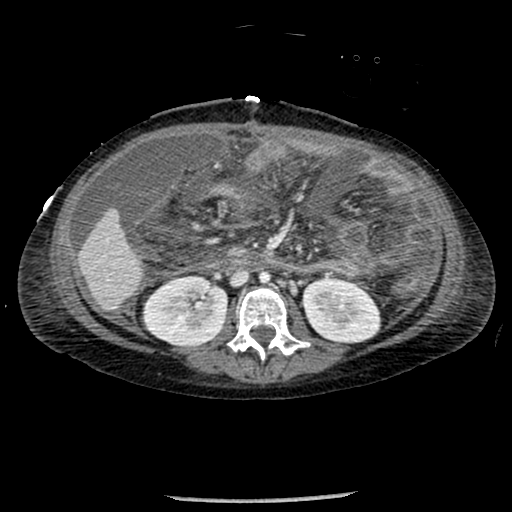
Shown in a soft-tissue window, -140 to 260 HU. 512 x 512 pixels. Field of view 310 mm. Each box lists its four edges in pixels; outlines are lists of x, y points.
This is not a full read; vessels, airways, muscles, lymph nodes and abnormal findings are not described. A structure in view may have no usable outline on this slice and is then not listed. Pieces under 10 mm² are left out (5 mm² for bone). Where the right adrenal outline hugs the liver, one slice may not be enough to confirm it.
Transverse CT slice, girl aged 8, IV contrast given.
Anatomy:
Liver at outline (109, 208) (118, 210) (123, 235) (131, 250) (141, 261) (143, 273) (137, 288) (128, 298) (110, 310) (103, 310) (84, 280) (78, 264) (78, 251) (102, 214). Duodenum: left=189, top=256, right=299, bottom=273. The right kidney is at outline (190, 275) (201, 276) (225, 291) (226, 312) (221, 329) (211, 340) (196, 346) (179, 346) (160, 339) (146, 328) (143, 309) (148, 298) (161, 285). The left kidney is at outline (322, 278) (336, 278) (351, 282) (359, 286) (372, 299) (380, 313) (379, 329) (372, 337) (356, 343) (340, 342) (322, 336) (312, 327) (306, 315) (303, 293) (309, 283). Bones at outline (260, 288) (270, 289) (279, 296) (284, 304) (288, 332) (296, 340) (308, 342) (308, 346) (298, 347) (290, 354) (284, 354) (277, 346) (270, 348) (269, 345) (275, 337) (276, 330) (271, 324) (263, 322) (253, 325) (248, 332) (263, 349) (265, 354) (263, 359) (259, 352) (250, 345) (243, 351) (239, 349) (235, 351) (228, 345) (238, 333) (239, 311) (243, 299) (249, 292). The skin surface is at outline (245, 97) (288, 102) (378, 130) (412, 148) (438, 171) (479, 228) (493, 264) (493, 306) (486, 324) (473, 339) (451, 353) (375, 383) (299, 398) (233, 400) (181, 395) (124, 381) (50, 348) (31, 331) (18, 300) (18, 267) (22, 251) (45, 203) (79, 163) (113, 136) (163, 110) (207, 100).